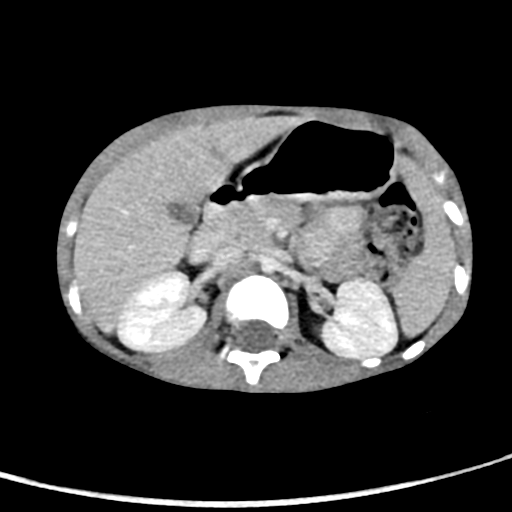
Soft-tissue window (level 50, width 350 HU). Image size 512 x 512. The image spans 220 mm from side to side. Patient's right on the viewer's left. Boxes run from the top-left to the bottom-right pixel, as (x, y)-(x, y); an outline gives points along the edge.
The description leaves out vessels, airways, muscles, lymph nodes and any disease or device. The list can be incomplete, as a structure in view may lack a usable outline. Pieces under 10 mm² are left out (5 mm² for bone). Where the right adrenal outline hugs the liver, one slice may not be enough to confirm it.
Axial CT, female aged 3, with contrast.
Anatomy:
- Liver: outline (274, 116) (305, 118) (237, 161) (224, 179) (199, 201) (170, 198) (162, 203) (163, 218) (189, 232) (183, 253) (175, 265) (135, 284) (119, 307) (113, 330) (103, 331) (84, 304) (74, 263) (80, 219) (101, 179) (124, 156) (164, 134) (210, 122)
- Right kidney: outline (168, 271) (180, 272) (187, 278) (189, 291) (184, 304) (197, 305) (205, 310) (203, 325) (191, 339) (169, 351) (147, 353) (126, 346) (117, 334) (117, 320) (126, 298) (144, 280); (198, 291)-(208, 303)
- Gallbladder: (163, 200)-(197, 227)
- Duodenum: outline (226, 182) (234, 182) (237, 184) (247, 200) (234, 205) (222, 214) (221, 222) (223, 232) (217, 246) (207, 259) (198, 264) (193, 264) (188, 259) (188, 248) (192, 236) (202, 223) (206, 197) (215, 188)
- Pancreas: outline (262, 199) (275, 199) (298, 205) (302, 212) (301, 219) (294, 225) (287, 225) (278, 217) (267, 217) (265, 219) (265, 228) (273, 239) (273, 242) (269, 245) (245, 249) (237, 245) (223, 243) (222, 239) (225, 232) (224, 214) (249, 201)
- Spinal canal: (236, 320)-(272, 351)
- Stomach: outline (314, 118) (373, 128) (389, 136) (396, 145) (397, 153) (388, 184) (367, 199) (249, 197) (240, 186) (240, 175) (264, 160) (295, 125)
- Small intestine: outline (313, 204) (357, 204) (364, 208) (362, 257) (365, 274) (347, 277) (334, 283) (310, 274) (294, 259) (288, 246) (291, 231) (306, 222) (305, 209)
- Left kidney: outline (351, 278) (362, 278) (375, 283) (390, 304) (397, 326) (397, 339) (386, 353) (367, 358) (345, 357) (329, 349) (320, 336) (322, 324) (334, 312) (338, 287)
- Large intestine: outline (396, 180) (405, 185) (416, 204) (419, 225) (416, 238) (418, 250) (415, 257) (401, 270) (389, 291) (368, 273) (364, 260) (363, 238) (367, 213)
- Spleen: outline (401, 155) (411, 159) (420, 168) (435, 190) (449, 225) (454, 249) (453, 272) (445, 301) (430, 324) (411, 337) (406, 337) (402, 331) (394, 286) (403, 270) (421, 255) (425, 244) (425, 225) (420, 207) (400, 173) (398, 161)
- Skeleton: (68, 286)-(80, 312); (226, 275)-(288, 328); outline (234, 350) (256, 354) (271, 350) (278, 354) (279, 359) (275, 362) (268, 363) (261, 370) (256, 383) (251, 384) (246, 380) (246, 375) (243, 368) (236, 363) (228, 361) (227, 357) (229, 353); (363, 357)-(379, 367); (403, 341)-(424, 359); (443, 202)-(463, 224); (454, 266)-(468, 293)
- Outer skin contour: outline (222, 104) (349, 109) (384, 115) (411, 125) (436, 148) (455, 174) (465, 200) (472, 233) (473, 265) (469, 297) (463, 313) (429, 350) (402, 367) (338, 387) (297, 393) (254, 393) (193, 388) (154, 378) (104, 355) (78, 334) (60, 296) (56, 248) (62, 213) (82, 173) (112, 140) (146, 120) (175, 110)